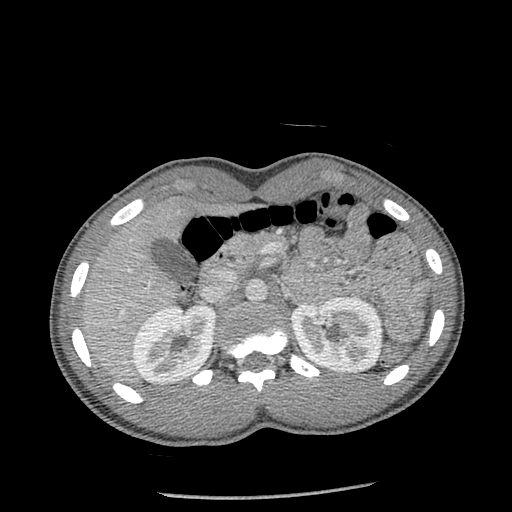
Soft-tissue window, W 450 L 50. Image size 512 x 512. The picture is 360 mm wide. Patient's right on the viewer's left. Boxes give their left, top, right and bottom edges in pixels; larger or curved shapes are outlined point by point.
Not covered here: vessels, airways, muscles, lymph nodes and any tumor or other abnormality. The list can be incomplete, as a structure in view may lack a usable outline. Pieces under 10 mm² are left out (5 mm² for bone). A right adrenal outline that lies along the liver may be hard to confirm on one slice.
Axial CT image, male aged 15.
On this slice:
Liver at outline (172, 196) (205, 203) (259, 205) (233, 214) (195, 213) (188, 218) (177, 237) (160, 233) (148, 240) (148, 259) (174, 284) (175, 297) (169, 304) (150, 313) (137, 328) (131, 343) (130, 360) (140, 382) (126, 383) (113, 377) (97, 362) (86, 341) (82, 323) (86, 282) (94, 262) (113, 235) (150, 207). Right kidney: outline (197, 305) (209, 306) (215, 312) (212, 346) (207, 359) (193, 374) (179, 382) (165, 385) (147, 382) (138, 373) (132, 355) (140, 328) (151, 316) (164, 308) (178, 306) (184, 310). The gallbladder is at left=148, top=235, right=197, bottom=281. Large intestine at left=178, top=282, right=197, bottom=303; outline (320, 189) (347, 192) (357, 199) (348, 212) (345, 231) (340, 235) (328, 233) (316, 225) (302, 225) (288, 230) (269, 229) (252, 234) (242, 232) (225, 240) (200, 262) (180, 240) (182, 232) (194, 216) (234, 216) (263, 206) (297, 200); left=366, top=210, right=399, bottom=240; outline (386, 340) (404, 345) (410, 349) (404, 355) (393, 362) (385, 366) (382, 366) (380, 365) (380, 359) (382, 355) (384, 342). Duodenum: outline (223, 245) (225, 245) (229, 251) (229, 257) (226, 262) (216, 268) (203, 270) (201, 268) (202, 264) (213, 256). The pancreas is at outline (263, 233) (272, 233) (284, 236) (288, 242) (286, 245) (277, 241) (270, 241) (265, 243) (260, 247) (257, 260) (251, 269) (236, 269) (233, 264) (233, 254) (236, 248) (248, 238). Spinal canal: left=244, top=352, right=267, bottom=371. Small intestine at outline (359, 203) (367, 207) (364, 224) (369, 239) (376, 243) (404, 233) (419, 254) (419, 270) (429, 279) (423, 323) (412, 342) (392, 339) (380, 311) (363, 296) (344, 293) (317, 303) (295, 305) (282, 290) (282, 266) (296, 250) (300, 232) (305, 228) (317, 228) (328, 236) (341, 238) (348, 230) (350, 212). Left kidney: outline (338, 297) (353, 297) (367, 302) (375, 310) (381, 324) (379, 356) (364, 371) (322, 369) (308, 359) (294, 336) (291, 317) (296, 307) (320, 304). The skeleton is at left=71, top=263, right=88, bottom=295; outline (76, 329) (81, 332) (86, 344) (90, 358) (89, 365) (83, 362) (74, 348) (72, 342) (72, 334); outline (135, 200) (140, 200) (142, 203) (142, 207) (139, 212) (123, 223) (114, 224) (112, 222) (112, 218) (114, 215) (123, 207); outline (118, 383) (130, 387) (136, 392) (141, 400) (138, 403) (132, 403) (122, 398) (114, 390) (114, 385); left=193, top=370, right=211, bottom=385; outline (275, 332) (280, 332) (286, 338) (285, 345) (280, 351) (276, 353) (267, 354) (254, 350) (239, 358) (235, 357) (231, 352) (236, 346) (241, 344) (248, 338) (253, 336) (270, 336); outline (266, 369) (271, 370) (274, 373) (274, 377) (272, 379) (265, 380) (263, 382) (262, 387) (259, 390) (251, 382) (244, 382) (238, 379) (240, 374) (244, 371) (248, 370) (252, 372) (260, 372); left=292, top=357, right=318, bottom=378; outline (387, 200) (394, 202) (404, 209) (408, 217) (406, 219) (398, 219) (393, 216) (385, 207) (384, 204); outline (404, 365) (408, 368) (408, 370) (400, 380) (389, 385) (384, 382) (384, 379) (392, 370); left=426, top=250, right=441, bottom=273; left=429, top=310, right=443, bottom=344. Outer skin contour: outline (306, 152) (332, 154) (373, 170) (419, 202) (444, 231) (459, 262) (464, 308) (457, 346) (441, 375) (427, 391) (401, 411) (361, 429) (335, 435) (304, 435) (266, 428) (223, 445) (168, 447) (129, 435) (97, 416) (65, 379) (50, 338) (54, 279) (60, 260) (79, 228) (131, 182) (167, 162) (209, 156) (258, 168).